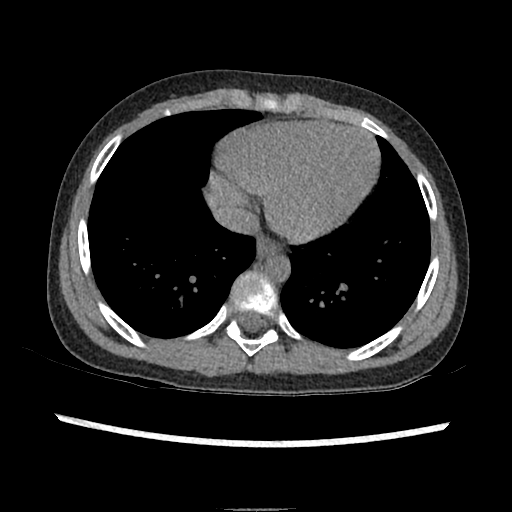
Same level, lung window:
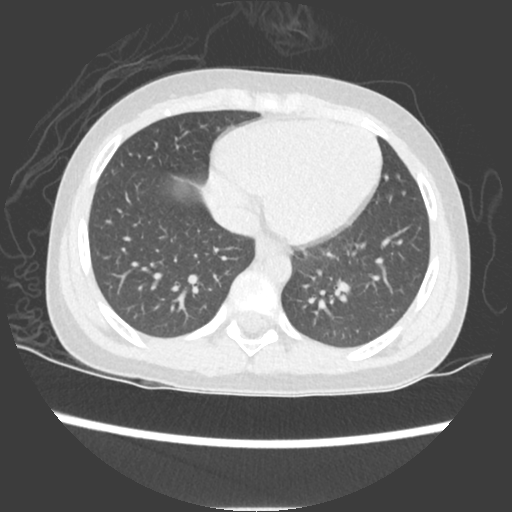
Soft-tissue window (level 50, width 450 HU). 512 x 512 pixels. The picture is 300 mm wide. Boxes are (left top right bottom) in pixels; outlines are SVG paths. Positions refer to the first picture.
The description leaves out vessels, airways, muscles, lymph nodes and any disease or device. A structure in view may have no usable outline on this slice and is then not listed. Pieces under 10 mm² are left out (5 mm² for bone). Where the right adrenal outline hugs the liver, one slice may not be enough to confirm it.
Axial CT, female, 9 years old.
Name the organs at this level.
Right lung, heart, spinal canal, esophagus and left lung.
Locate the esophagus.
Outline M261 237L275 241L280 247L279 250L272 254L260 255L258 251V241Z; about 1.1 cm² on this slice.
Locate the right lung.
Outline M206 110H248L260 115L254 121L227 129L213 142L206 180L196 187L220 226L254 240L255 256L231 282L227 296L204 325L175 337H155L127 323L110 306L96 282L88 239L90 206L100 175L127 138L162 118Z with a hole M191 275L198 278L195 284L187 281Z; about 88.8 cm² on this slice.
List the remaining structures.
- Heart: outline M296 116L332 118L359 126L373 136L379 153L377 179L355 209L334 228L303 242L270 237L239 222L217 200L210 178L212 153L225 135L258 120Z; about 57.6 cm² on this slice
- Spinal canal: outline M249 311H256L263 317L262 327L254 332L246 331L240 323L242 315Z
- Left lung: outline M379 138L397 153L417 183L429 219V262L411 304L385 332L354 347H335L301 333L288 320L280 295L292 273L290 255L293 248L303 250L334 236L354 221L372 197L382 169Z with a hole M339 281L350 287L341 293L346 297L344 302L335 294Z; about 58.5 cm² on this slice
- Skeleton: outline M81 220H83L87 231V242L89 250V266L87 272H85L82 268L78 250L77 234Z; outline M116 136H119V142L117 146L98 176L93 181H91L90 174L92 166L98 154L107 143Z; outline M101 303L109 308L136 333L143 344L142 346L132 343L110 325L100 310L99 304Z; outline M223 306L225 307V317L213 331L196 338H188V336L208 324L218 314Z; outline M233 321L236 323L239 329V335L244 339L257 340L270 330H273L276 333L277 339L261 347L253 354L248 355L240 345L227 333V327Z; outline M260 279H265L269 283L274 294V304L268 310V313L260 312L253 308L241 307L242 302L246 303L248 301L249 296L257 295L259 293L261 294L263 292L262 288L259 286Z; (279 315 299 338); outline M398 327L400 328L398 334L387 345L374 354L358 360L348 358V356L352 352L394 328Z; (361 118 386 137); outline M435 258H437L438 261V273L436 279L427 299L420 308H417L418 294L420 288L428 271V268Z; outline M419 174L426 179L434 194L436 202L435 218H432L428 212L418 182Z
- Outer skin contour: outline M211 69L315 76L352 84L398 105L431 137L451 172L461 200L469 250V281L457 335L443 358L426 375L394 389L360 393H209L95 369L78 360L62 343L48 309L46 277L56 199L70 160L93 126L133 92L169 76Z